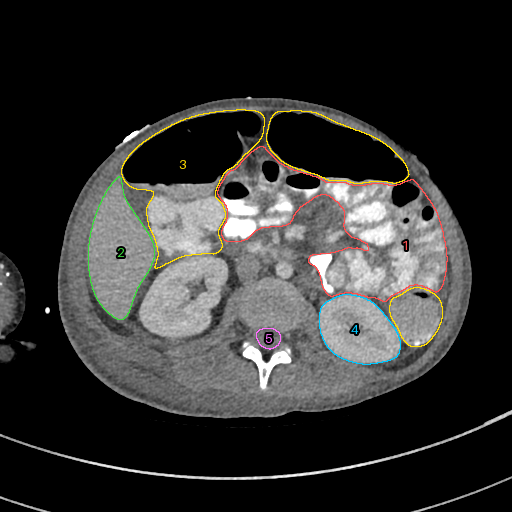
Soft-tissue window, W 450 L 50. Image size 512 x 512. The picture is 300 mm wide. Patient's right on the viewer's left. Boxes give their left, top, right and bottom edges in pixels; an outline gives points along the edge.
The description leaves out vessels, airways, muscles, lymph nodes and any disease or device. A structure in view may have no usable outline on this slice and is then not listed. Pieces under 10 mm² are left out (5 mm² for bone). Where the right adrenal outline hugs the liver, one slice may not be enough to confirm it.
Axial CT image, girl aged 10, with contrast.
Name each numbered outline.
1: small intestine
2: liver
3: large intestine
4: left kidney
5: spinal canal
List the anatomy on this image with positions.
Liver: outline (118, 176) (127, 202) (154, 246) (151, 266) (123, 319) (113, 317) (99, 303) (88, 270) (92, 223) (102, 197)
Large intestine: outline (236, 109) (260, 112) (264, 126) (259, 141) (223, 174) (216, 188) (215, 196) (225, 211) (218, 230) (221, 249) (213, 254) (185, 255) (155, 268) (158, 252) (146, 215) (153, 192) (133, 188) (124, 181) (121, 174) (124, 161) (139, 144) (171, 124) (198, 114); outline (290, 110) (316, 112) (379, 139) (403, 160) (408, 176) (396, 183) (353, 183) (328, 180) (284, 163) (270, 150) (266, 133) (275, 112); left=389, top=287, right=442, bottom=346
Right kidney: outline (199, 256) (219, 257) (225, 261) (228, 270) (219, 302) (210, 310) (209, 326) (190, 337) (169, 337) (149, 331) (140, 322) (138, 312) (151, 285) (167, 266)
Small intestine: outline (259, 146) (265, 147) (285, 166) (326, 182) (395, 185) (413, 179) (435, 208) (443, 231) (447, 261) (441, 288) (435, 292) (421, 285) (410, 285) (386, 301) (350, 292) (328, 295) (318, 271) (308, 262) (309, 256) (347, 247) (364, 250) (368, 247) (345, 231) (343, 209) (325, 194) (301, 206) (286, 225) (262, 227) (241, 241) (224, 240) (221, 230) (227, 209) (217, 194) (218, 187) (225, 175)
Duodenum: left=243, top=239, right=297, bottom=260
Spinal canal: left=256, top=328, right=280, bottom=349
Left kidney: outline (342, 294) (366, 298) (383, 312) (400, 340) (400, 349) (396, 357) (387, 361) (362, 364) (343, 359) (327, 347) (319, 328) (320, 308) (326, 301)
Bones: outline (245, 343) (256, 348) (260, 352) (261, 359) (265, 363) (267, 363) (276, 352) (282, 350) (285, 351) (286, 349) (289, 350) (288, 355) (291, 360) (288, 363) (277, 363) (274, 365) (267, 377) (265, 387) (262, 388) (260, 386) (259, 370) (256, 363) (252, 359) (247, 358) (243, 355)
Skin surface: left=1, top=254, right=25, bottom=363; outline (244, 98) (292, 100) (344, 113) (413, 154) (444, 195) (459, 222) (469, 251) (469, 302) (451, 346) (416, 379) (362, 403) (334, 411) (297, 412) (273, 418) (209, 419) (167, 413) (121, 395) (94, 375) (74, 350) (58, 310) (58, 268) (68, 218) (88, 179) (120, 144) (146, 127) (207, 104)